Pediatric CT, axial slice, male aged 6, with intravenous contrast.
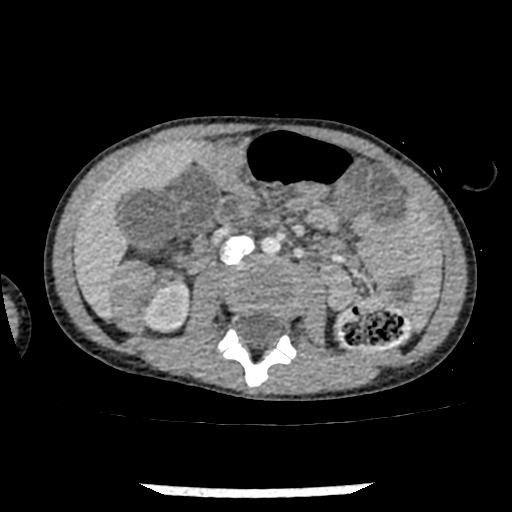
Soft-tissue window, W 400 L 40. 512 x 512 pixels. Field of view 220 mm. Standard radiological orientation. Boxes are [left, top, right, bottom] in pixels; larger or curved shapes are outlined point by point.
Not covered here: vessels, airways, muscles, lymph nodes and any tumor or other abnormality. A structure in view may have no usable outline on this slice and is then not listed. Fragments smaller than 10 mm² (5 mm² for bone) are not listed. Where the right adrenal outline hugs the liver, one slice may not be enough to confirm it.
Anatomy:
Liver: outline 182,139 193,141 194,152 187,166 173,180 163,186 128,186 113,201 112,222 126,246 109,276 111,319 108,321 88,303 76,275 75,243 84,210 100,186 130,159 154,147; [218, 137, 238, 143]. Large intestine: outline 126,259 143,260 150,264 156,272 150,287 142,299 146,328 134,334 127,333 117,323 111,299 110,279 112,272 120,262; [170, 234, 205, 267]; outline 276,128 302,132 343,146 353,153 355,161 339,180 330,185 302,182 280,186 258,181 246,169 243,160 244,148 258,134; outline 367,299 391,304 405,315 409,321 411,332 402,343 381,350 352,350 338,342 334,334 334,323 339,314 352,304. The gallbladder is at outline 135,186 150,186 160,189 170,195 175,202 178,213 177,226 172,237 161,245 155,247 136,245 122,236 114,223 113,209 117,198 124,191. Small intestine: [138, 248, 160, 254]; outline 243,138 247,139 241,152 240,177 256,192 259,199 257,207 251,214 216,223 210,231 179,239 180,211 170,185 195,162 197,141 236,144; outline 360,158 372,163 383,162 394,168 404,190 429,214 439,234 442,263 437,301 428,321 418,332 413,330 410,319 400,307 380,297 375,280 356,251 361,239 347,222 341,219 337,231 330,233 307,223 304,220 305,209 290,210 284,206 289,199 297,197 292,191 294,187 302,184 333,186; [321, 264, 353, 309]. The right kidney is at [145, 282, 189, 333]. The skeleton is at outline 231,329 236,333 238,343 247,352 249,360 255,365 262,362 265,357 276,348 278,342 283,336 287,336 289,339 289,343 295,350 295,355 288,363 272,364 267,369 267,378 258,385 250,386 246,381 246,372 241,363 235,359 224,357 223,351 218,347 220,342. Outer skin contour at outline 6,290 10,290 17,293 25,303 29,315 29,320 27,327 23,331 18,331 15,329 5,307 1,303 1,300 3,300 7,304 16,324 21,328 24,325 26,319 24,309 19,300 15,296 8,293 1,295 1,292; outline 195,116 326,120 371,134 420,166 447,193 459,212 471,239 477,269 471,314 447,356 426,373 396,387 373,393 319,401 262,401 123,371 81,349 57,323 44,291 44,249 56,207 74,177 103,150 157,124.